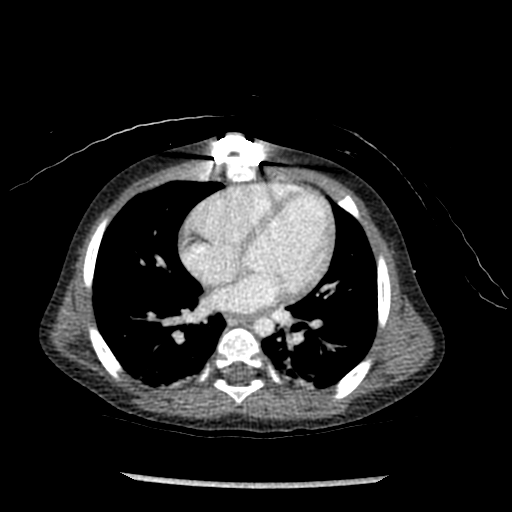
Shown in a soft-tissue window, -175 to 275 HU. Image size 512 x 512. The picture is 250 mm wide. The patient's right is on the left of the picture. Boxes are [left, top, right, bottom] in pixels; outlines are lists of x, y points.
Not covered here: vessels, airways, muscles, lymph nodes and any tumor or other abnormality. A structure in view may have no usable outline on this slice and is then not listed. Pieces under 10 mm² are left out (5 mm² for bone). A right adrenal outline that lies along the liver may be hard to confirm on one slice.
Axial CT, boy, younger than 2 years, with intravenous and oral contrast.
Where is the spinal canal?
At [224, 361, 251, 386].
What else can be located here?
Right lung: outline 175,181 217,182 221,185 188,211 177,231 177,255 185,270 201,287 201,292 192,307 182,307 178,313 165,316 149,310 144,318 163,328 171,328 169,336 178,346 186,341 185,331 190,327 206,325 217,315 225,324 215,347 199,369 166,383 152,384 129,372 100,332 93,302 94,272 104,234 124,206 138,195 with a hole 155,253 164,259 168,272 155,265
Heart: outline 256,181 302,183 319,191 327,200 333,219 331,255 320,278 293,301 250,312 222,309 182,262 178,251 179,230 194,207 205,198 229,186
Esophagus: [233, 314, 254, 326]
Left lung: outline 332,202 358,221 369,241 376,265 377,325 365,356 337,382 318,387 278,369 262,350 261,343 280,331 284,332 291,346 302,341 303,333 291,330 296,320 288,307 310,292 328,268 335,242
Skeleton: outline 103,221 105,221 105,225 99,241 93,267 93,273 88,286 84,281 83,275 86,252 93,235; outline 91,329 94,329 99,334 118,363 119,368 116,371 116,377 106,369 98,357 90,337; [200, 371, 207, 381]; outline 218,380 223,380 228,386 234,387 247,387 254,380 259,380 263,384 238,402 228,393 215,386 215,383; [216, 328, 261, 367]; [228, 168, 252, 181]; [271, 372, 278, 381]; outline 367,361 369,361 369,366 361,381 347,395 341,398 337,398 336,395 338,393 338,384 340,381 358,365; [339, 196, 358, 216]; [378, 257, 390, 325]
Outer skin contour: outline 225,134 240,134 335,161 366,182 385,203 401,232 417,281 443,335 443,353 437,367 412,392 367,417 335,427 268,433 205,431 150,421 123,412 72,379 48,357 40,340 42,317 74,233 96,195 116,175 144,158